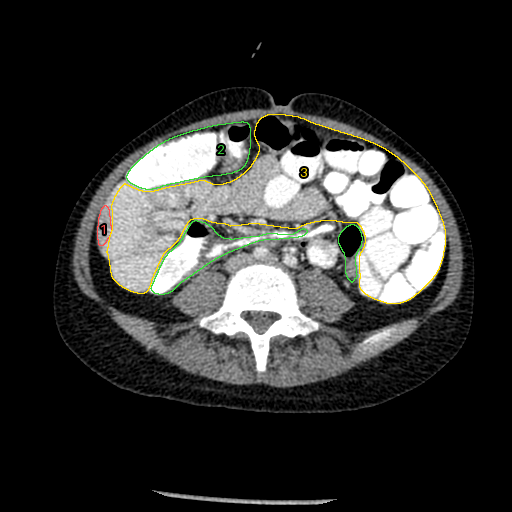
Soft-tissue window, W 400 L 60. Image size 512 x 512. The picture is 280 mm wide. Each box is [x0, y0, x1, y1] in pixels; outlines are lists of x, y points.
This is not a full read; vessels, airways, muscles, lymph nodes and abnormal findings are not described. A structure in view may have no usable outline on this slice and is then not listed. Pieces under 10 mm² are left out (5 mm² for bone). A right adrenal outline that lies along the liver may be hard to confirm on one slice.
Pediatric CT, axial slice, 8 y, girl, with intravenous and oral contrast.
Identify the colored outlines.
1: liver
2: large intestine
3: small intestine
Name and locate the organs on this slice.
Liver: [97, 205, 111, 245]
Small intestine: outline 267,114 298,116 373,142 397,156 421,179 443,221 445,246 439,269 418,293 400,303 386,303 365,294 359,287 359,255 365,242 364,233 356,222 335,220 288,228 258,223 230,226 194,218 163,254 146,292 130,291 112,278 106,251 112,229 111,204 119,188 125,183 139,190 153,191 198,180 213,184 229,182 242,174 255,159 259,150 254,136 255,126
Large intestine: outline 241,121 247,122 250,127 249,154 241,169 152,189 138,187 127,180 130,168 165,140 207,126; outline 194,220 205,222 222,237 231,239 266,233 292,234 302,228 307,232 298,237 264,239 250,243 211,261 182,281 172,291 164,294 154,293 150,288 164,257 180,241; [338, 224, 362, 282]
Skeleton: outline 255,264 273,266 285,272 295,290 299,312 318,325 305,335 298,333 290,337 280,333 270,337 265,369 262,371 256,367 251,340 245,332 239,330 231,335 223,331 215,333 200,325 203,318 221,308 228,285 236,273 with a hole 247,310 272,311 279,319 264,334 259,335 240,317
Outer skin contour: outline 229,87 257,88 281,101 316,93 349,102 412,146 450,189 465,219 473,251 471,322 457,353 419,386 378,405 333,413 266,413 196,406 117,387 87,367 65,344 54,316 54,274 62,234 79,196 100,168 137,135 184,104